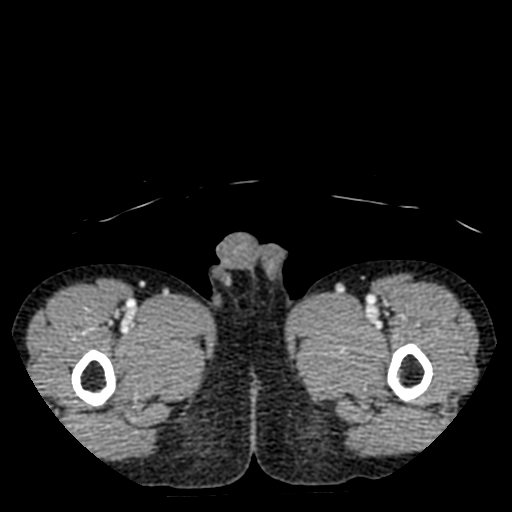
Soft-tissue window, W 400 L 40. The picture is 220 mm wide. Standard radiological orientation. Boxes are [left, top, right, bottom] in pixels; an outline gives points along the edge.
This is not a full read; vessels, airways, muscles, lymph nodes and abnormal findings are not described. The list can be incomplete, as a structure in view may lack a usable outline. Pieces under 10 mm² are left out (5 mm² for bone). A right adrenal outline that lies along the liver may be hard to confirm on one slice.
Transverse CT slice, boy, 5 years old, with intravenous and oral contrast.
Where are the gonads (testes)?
At [212, 266, 231, 285]; [261, 243, 286, 279].
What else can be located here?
Skeleton: [71, 350, 115, 405]; [387, 343, 432, 400]
Outer skin contour: outline 235,234 248,234 285,247 289,251 288,258 284,260 286,278 296,289 305,288 352,264 405,259 442,266 460,276 477,292 493,327 491,353 464,403 426,446 384,475 336,485 289,485 263,473 251,472 227,485 189,490 153,486 123,474 93,453 65,426 34,383 16,342 16,317 31,291 58,272 99,263 147,266 199,285 207,279 220,245